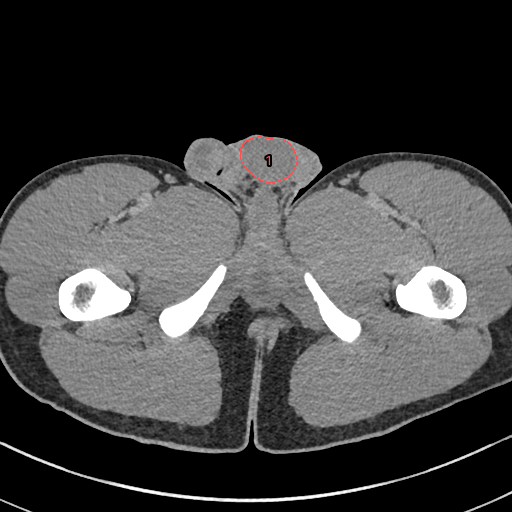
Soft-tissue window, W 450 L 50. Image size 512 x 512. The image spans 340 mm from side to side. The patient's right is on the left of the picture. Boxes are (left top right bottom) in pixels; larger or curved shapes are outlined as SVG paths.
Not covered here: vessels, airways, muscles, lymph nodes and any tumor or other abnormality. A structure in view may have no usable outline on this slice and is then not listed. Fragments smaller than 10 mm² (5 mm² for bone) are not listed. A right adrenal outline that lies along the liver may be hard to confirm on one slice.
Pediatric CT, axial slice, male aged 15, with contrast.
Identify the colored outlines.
1: gonad (testis)
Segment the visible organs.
| Label | Position |
|---|---|
| Gonad (testis) | (240 136 297 182) |
| Skeleton | outline M87 268L98 269L118 287L127 291L130 295L127 306L121 311L94 320H71L66 317L59 308V287L67 278Z; outline M220 265H223L226 269L223 279L203 313L187 331L176 337L169 336L160 325L159 317L161 313L166 308L182 302L193 295Z; outline M307 272L315 280L330 301L340 311L359 323V334L351 342L345 341L336 335L323 320L317 302L305 282L304 275Z; outline M430 265L449 272L464 285L466 305L459 315L453 318H432L407 310L398 303L396 299L398 284L405 285L424 266Z |
| Outer skin contour | outline M255 135L296 142L313 152L327 169L371 154L419 152L465 162L491 179L511 201V382L385 435L306 453H267L255 447L234 453H194L146 445L94 429L23 390L0 361V215L17 192L42 172L71 160L108 154H137L178 162L197 140L212 138L232 142Z |